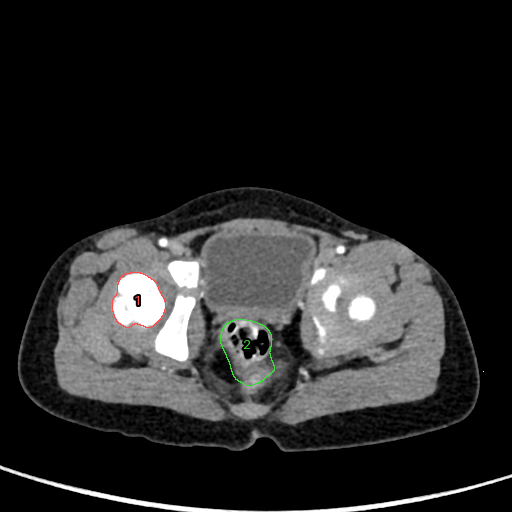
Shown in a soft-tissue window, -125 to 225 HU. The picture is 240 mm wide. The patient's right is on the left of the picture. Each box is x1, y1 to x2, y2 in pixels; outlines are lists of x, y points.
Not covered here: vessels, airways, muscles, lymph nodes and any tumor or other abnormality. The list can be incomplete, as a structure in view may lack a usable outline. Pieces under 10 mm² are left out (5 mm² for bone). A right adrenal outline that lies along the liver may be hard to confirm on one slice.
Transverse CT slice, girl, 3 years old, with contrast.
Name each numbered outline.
1: right femoral head
2: rectum
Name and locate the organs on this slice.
Urinary bladder: outline [256, 231, 301, 233, 312, 239, 314, 252, 299, 299, 289, 309, 210, 308, 205, 298, 204, 246, 216, 234]; about 17.3 cm² on this slice
Rectum: outline [235, 319, 251, 320, 262, 324, 271, 334, 269, 352, 274, 370, 262, 381, 253, 385, 245, 385, 235, 379, 220, 343, 222, 328, 226, 323]; about 6.1 cm² on this slice
Uterus and cervix: x1=227 y1=311 x2=261 y2=320
Right femoral head: outline [130, 272, 140, 272, 153, 279, 164, 298, 165, 309, 163, 315, 151, 327, 145, 327, 136, 323, 125, 327, 118, 323, 114, 317, 112, 299, 117, 292, 118, 281, 123, 274]; about 5.2 cm² on this slice
Left femoral head: outline [360, 292, 368, 294, 373, 298, 376, 304, 376, 312, 374, 316, 372, 319, 364, 323, 354, 321, 349, 317, 347, 313, 348, 304, 351, 298, 355, 294]; about 1.6 cm² on this slice
Other bones: outline [179, 295, 184, 297, 192, 297, 195, 300, 187, 322, 187, 357, 184, 360, 178, 360, 160, 353, 155, 347, 156, 337, 169, 318, 174, 308, 176, 298]; outline [174, 261, 197, 263, 198, 276, 197, 284, 195, 287, 178, 285, 168, 269, 169, 264]; x1=312 y1=269 x2=325 y2=283; x1=322 y1=285 x2=339 y2=311
Outer skin contour: outline [242, 186, 269, 188, 304, 198, 352, 222, 390, 236, 426, 260, 445, 279, 465, 319, 479, 372, 475, 403, 460, 421, 411, 439, 335, 453, 296, 455, 264, 442, 244, 449, 165, 447, 63, 421, 41, 409, 26, 394, 18, 375, 22, 334, 46, 273, 67, 248, 101, 230, 158, 216, 210, 192]